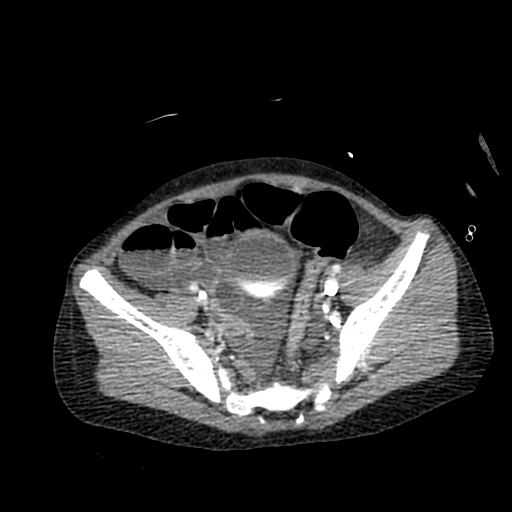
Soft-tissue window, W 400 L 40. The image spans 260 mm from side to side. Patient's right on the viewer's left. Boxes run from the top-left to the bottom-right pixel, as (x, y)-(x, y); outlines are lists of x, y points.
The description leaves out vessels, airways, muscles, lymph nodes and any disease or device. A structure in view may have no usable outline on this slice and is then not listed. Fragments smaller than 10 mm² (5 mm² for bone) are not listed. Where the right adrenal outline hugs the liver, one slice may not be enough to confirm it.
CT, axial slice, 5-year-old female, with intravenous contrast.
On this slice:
| Label | Position |
|---|---|
| Large intestine | outline (207, 198) (215, 199) (215, 208) (203, 230) (197, 255) (180, 280) (168, 287) (148, 289) (135, 282) (121, 268) (117, 252) (130, 230) (144, 222) (159, 219) (165, 207) (172, 202); outline (248, 181) (267, 181) (298, 191) (337, 190) (352, 202) (360, 223) (360, 237) (350, 256) (339, 262) (326, 263) (318, 270) (301, 348) (291, 362) (287, 358) (286, 341) (308, 250) (258, 219) (239, 199) (233, 190) |
| Small intestine | outline (223, 193) (232, 194) (262, 226) (233, 233) (227, 241) (223, 261) (229, 280) (241, 294) (269, 304) (263, 312) (256, 315) (223, 314) (215, 311) (211, 304) (209, 285) (216, 270) (206, 259) (205, 232) |
| Urinary bladder | outline (256, 229) (271, 232) (285, 241) (291, 248) (295, 261) (289, 280) (266, 296) (255, 296) (245, 291) (234, 281) (228, 269) (228, 255) (233, 242) (246, 231) |
| Skeleton | outline (93, 269) (97, 270) (112, 289) (139, 312) (163, 326) (182, 329) (195, 337) (195, 342) (211, 362) (219, 401) (210, 399) (192, 385) (157, 340) (126, 319) (117, 317) (117, 313) (80, 286) (84, 274); (218, 369)-(230, 389); outline (277, 387) (287, 387) (300, 391) (306, 390) (308, 393) (288, 409) (269, 409) (260, 405) (255, 405) (250, 408) (248, 413) (240, 415) (230, 411) (227, 407) (226, 399) (232, 392) (238, 395) (246, 396) (255, 392); (315, 386)-(330, 410); outline (418, 232) (428, 237) (413, 277) (401, 297) (377, 326) (349, 374) (344, 379) (337, 381) (336, 364) (341, 355) (339, 339) (344, 324) (356, 306) (373, 297) (391, 277) |
| Outer skin contour | outline (260, 156) (287, 156) (316, 162) (344, 174) (393, 208) (430, 216) (445, 227) (461, 247) (473, 271) (491, 324) (491, 352) (477, 382) (464, 395) (390, 429) (362, 437) (283, 447) (235, 451) (198, 449) (98, 427) (78, 418) (62, 400) (52, 367) (56, 323) (68, 271) (76, 255) (95, 236) (163, 184) (209, 164) |